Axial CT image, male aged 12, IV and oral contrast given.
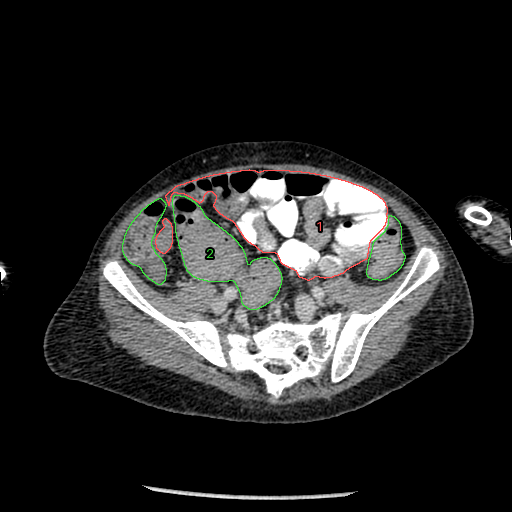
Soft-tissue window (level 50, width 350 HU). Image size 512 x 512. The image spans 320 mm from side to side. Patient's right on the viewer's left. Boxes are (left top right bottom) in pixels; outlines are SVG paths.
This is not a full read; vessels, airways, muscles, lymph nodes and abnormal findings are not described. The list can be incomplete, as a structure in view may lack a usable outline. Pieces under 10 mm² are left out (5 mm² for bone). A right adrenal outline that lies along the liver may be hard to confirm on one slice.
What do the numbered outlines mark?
1: small intestine
2: large intestine
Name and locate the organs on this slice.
Large intestine: outline M158 198H161L166 206L156 224L151 244L165 264L166 275L165 280L161 284H157L149 279L138 266L130 263L122 251L124 235L131 222L143 208Z; outline M174 195L185 196L200 206L209 219L238 242L248 264L260 257L270 258L276 264L282 279L272 300L257 309H249L242 304L240 293L232 280L207 281L192 276L186 270L175 232Z; (366 215 405 280). Small intestine at (155 218 172 253); outline M249 169L326 175L377 194L385 202L387 218L383 228L370 241L367 258L338 275L315 276L307 280L282 264L276 253L262 252L248 242L235 224L215 209L216 196L211 191L199 203L183 193L174 192L168 205L165 195L177 185L213 174Z. The skeleton is at (1 268 4 277); outline M110 262H116L139 294L153 308L167 318L184 323L188 321H207L212 324L216 330L226 365L219 366L212 363L196 351L179 334L124 296L104 275V268Z; outline M337 314L340 319L333 347L324 361L316 362L321 366L319 371L285 386L277 396L268 391L266 380L258 373L252 369L238 370L232 365L229 354L232 346L228 340L230 334L252 337L279 322L313 325L326 316Z with a hole M250 339L255 341L259 349L256 354L249 353L246 349Z with a hole M301 344L305 345L309 352L304 361L295 353Z with a hole M266 363H288L292 369L283 374H273L265 368Z; outline M422 248H428L435 254L438 268L427 279L391 306L374 323L365 336L353 369L345 377L333 381L332 363L336 344L350 316L353 313L370 314L378 310L402 284Z; (464 206 491 225). The outer skin contour is at (0 261 11 285); outline M261 140L299 141L326 148L379 174L411 197L446 237L467 282L473 310V328L467 342L433 369L372 403L342 415L303 423L231 421L175 413L54 372L44 355L46 329L77 282L100 233L117 210L152 177L189 154L220 144Z; outline M468 196H482L493 200L510 216V263L500 261L489 255L458 223L456 207L461 200Z.